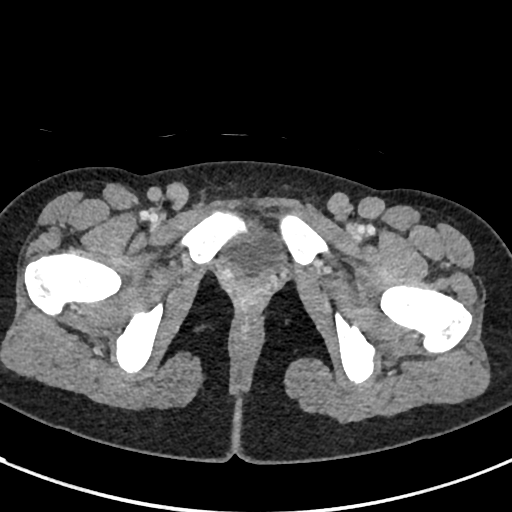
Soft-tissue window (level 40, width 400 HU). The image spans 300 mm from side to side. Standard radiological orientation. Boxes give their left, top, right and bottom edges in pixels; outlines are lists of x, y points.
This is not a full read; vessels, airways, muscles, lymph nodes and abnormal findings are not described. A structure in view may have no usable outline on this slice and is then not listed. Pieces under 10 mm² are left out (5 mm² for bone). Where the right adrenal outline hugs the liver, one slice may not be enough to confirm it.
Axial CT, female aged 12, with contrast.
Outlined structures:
Urinary bladder: left=221, top=229, right=284, bottom=276
Right proximal femur: outline (62, 253) (74, 254) (111, 268) (120, 278) (118, 290) (96, 301) (65, 301) (59, 313) (47, 314) (30, 299) (25, 285) (24, 271) (26, 266) (36, 259)
Left proximal femur: outline (396, 285) (429, 289) (461, 303) (471, 316) (465, 334) (446, 351) (434, 353) (427, 350) (424, 346) (424, 334) (421, 331) (395, 322) (380, 307) (382, 293)
Other bones: outline (158, 304) (161, 304) (162, 314) (149, 357) (140, 369) (127, 372) (120, 366) (116, 357) (117, 340) (136, 313) (147, 313); outline (216, 212) (235, 216) (243, 222) (245, 229) (238, 231) (231, 236) (207, 262) (195, 262) (190, 256) (189, 248) (182, 243) (182, 240) (192, 228); left=281, top=215, right=327, bottom=264; outline (337, 313) (350, 327) (355, 326) (374, 349) (372, 372) (362, 382) (356, 383) (351, 380) (342, 365) (335, 321)
Skin surface: outline (227, 160) (302, 166) (374, 188) (420, 190) (456, 202) (483, 219) (510, 246) (511, 251) (510, 408) (451, 435) (379, 453) (319, 463) (257, 465) (239, 459) (198, 463) (125, 451) (44, 427) (1, 406) (1, 208) (37, 182) (75, 168) (106, 166) (149, 173)